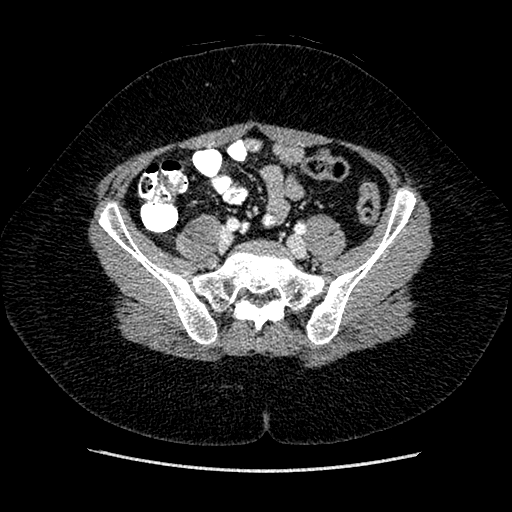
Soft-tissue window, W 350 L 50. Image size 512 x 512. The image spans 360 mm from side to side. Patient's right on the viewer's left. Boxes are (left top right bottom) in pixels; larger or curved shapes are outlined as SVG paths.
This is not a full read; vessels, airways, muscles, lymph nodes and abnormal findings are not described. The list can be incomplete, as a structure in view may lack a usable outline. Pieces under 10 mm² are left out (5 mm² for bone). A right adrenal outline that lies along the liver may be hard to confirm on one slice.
Axial CT, boy aged 13, IV and oral contrast given.
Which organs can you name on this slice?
Large intestine and small intestine.
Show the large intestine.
Outline M166 159L175 160L183 165L187 176V187L183 193L174 198V205L178 214L175 225L166 231L156 232L148 229L142 222L141 207L148 200L139 194L138 184L144 169L149 163Z; (302 156 348 181); (356 181 379 226); about 22.8 cm² on this slice.
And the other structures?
Small intestine: outline M210 148L216 149L222 157V162L218 173L229 176L234 184L243 186L248 190L247 197L240 205H234L225 202L210 184V178L200 172L194 165L192 161V155L194 152Z; (226 138 263 161); (239 221 249 234); outline M267 164L278 165L283 170L284 177L289 172L292 173L305 191L303 198L297 201L292 200L288 196L285 197L290 204L288 214L281 224L270 229L265 228L262 224V217L267 208V192L265 184L258 171L262 166Z; (272 144 304 167); (315 147 331 155); about 22.9 cm² on this slice
Skeleton: outline M109 203H114L117 206L129 236L138 250L159 268L179 275L187 282L215 324H210L217 333V339L213 343H200L192 338L182 323L167 288L101 226L99 219Z; outline M242 252L259 257L287 259L301 272L320 277L324 282L321 291L298 307L306 293L303 291L306 286L296 275L287 279L280 287L285 297L289 298L290 304L283 306V315L278 320L267 319L257 329L252 319L236 317L234 311L236 304L246 300L261 308L272 301H278L281 295L276 287L259 292L243 286L230 302L229 299L236 288L235 275L218 278L209 276L199 281V287L202 291L209 292L211 301L196 291L193 285V278L215 272L228 258Z; (220 289 227 299); outline M404 190L413 194L415 198L407 221L365 275L352 288L336 333L324 343H315L309 338L307 329L315 308L325 299L330 284L338 276L357 269L375 252L385 235L396 195L399 191Z
Outer skin contour: outline M249 42L306 44L359 65L390 88L457 155L498 197L510 217V294L501 323L480 359L464 381L433 408L401 425L361 439L332 445H286L271 437H262L246 445L199 447L130 433L91 414L56 384L17 336L2 298L1 229L93 116L126 85L165 60L209 48Z